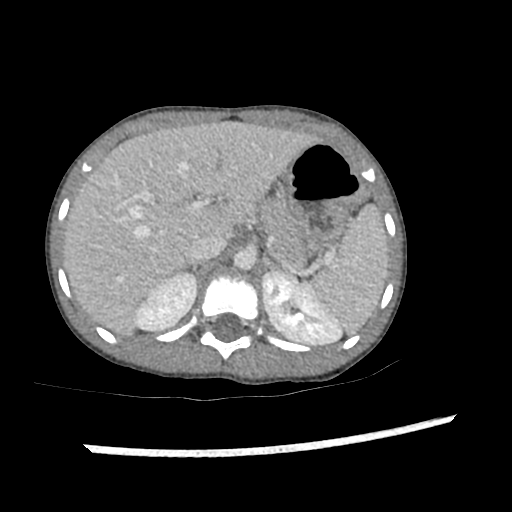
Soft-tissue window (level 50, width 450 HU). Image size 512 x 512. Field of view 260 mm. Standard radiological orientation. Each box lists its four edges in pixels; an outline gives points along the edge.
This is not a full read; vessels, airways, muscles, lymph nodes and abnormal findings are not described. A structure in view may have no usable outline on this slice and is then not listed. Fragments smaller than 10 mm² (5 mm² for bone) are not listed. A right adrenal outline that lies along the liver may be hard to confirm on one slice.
Pediatric CT, axial slice, female aged 5, IV contrast given.
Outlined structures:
[{"structure": "spinal canal", "location": ["left=212, top=313, right=243, bottom=341"]},
{"structure": "liver", "location": ["outline (216, 121) (302, 131) (322, 138) (303, 147) (289, 161) (262, 196) (253, 222) (238, 223) (225, 237) (204, 237) (188, 245) (187, 255) (191, 264) (164, 276) (145, 292) (133, 315) (136, 329) (131, 335) (104, 328) (90, 318) (76, 301) (62, 260) (66, 221) (79, 189) (97, 164) (129, 138) (155, 130)"], "area": "74.4 cm²"},
{"structure": "spleen", "location": ["outline (369, 203) (377, 206) (383, 220) (387, 239) (387, 274) (374, 310) (360, 329) (348, 335) (332, 307) (320, 299) (310, 283) (322, 270) (336, 265) (338, 248) (344, 235) (358, 212)"], "area": "15.1 cm²"},
{"structure": "stomach", "location": ["outline (317, 142) (331, 144) (343, 152) (366, 185) (370, 199) (354, 214) (338, 241) (312, 253) (277, 179) (301, 151)"], "area": "16.5 cm²"},
{"structure": "pancreas", "location": ["outline (270, 196) (281, 198) (296, 219) (303, 235) (308, 254) (308, 263) (305, 266) (291, 263) (280, 256) (275, 249) (271, 235) (260, 225) (258, 218) (260, 203) (264, 198)"], "area": "5.5 cm²"},
{"structure": "right kidney", "location": ["outline (181, 270) (190, 271) (195, 276) (197, 282) (197, 294) (188, 312) (178, 322) (162, 330) (150, 331) (139, 328) (135, 323) (135, 315) (142, 299) (161, 280)"], "area": "6.7 cm²"},
{"structure": "left kidney", "location": ["outline (270, 270) (283, 270) (306, 281) (316, 297) (327, 305) (336, 317) (343, 332) (342, 336) (337, 341) (321, 345) (306, 345) (282, 336) (270, 320) (262, 297) (261, 278)"], "area": "10.6 cm²"},
{"structure": "bones", "location": ["left=58, top=199, right=69, bottom=219", "left=58, top=269, right=70, bottom=296", "left=82, top=163, right=91, bottom=171", "left=96, top=327, right=115, bottom=343", "outline (194, 316) (196, 318) (196, 322) (178, 338) (171, 341) (162, 341) (157, 338) (162, 334) (184, 326) (189, 323)", "outline (208, 331) (216, 339) (225, 343) (239, 339) (242, 336) (247, 336) (249, 337) (250, 344) (245, 348) (237, 348) (233, 350) (226, 358) (224, 358) (216, 348) (201, 342) (200, 340) (202, 336)", "left=202, top=277, right=257, bottom=319", "left=268, top=336, right=309, bottom=351", "left=343, top=335, right=359, bottom=348", "left=362, top=168, right=374, bottom=181", "left=381, top=284, right=392, bottom=307", "left=385, top=214, right=395, bottom=235"]},
{"structure": "skin surface", "location": ["outline (260, 105) (304, 108) (336, 120) (359, 139) (387, 176) (403, 220) (407, 258) (403, 292) (386, 332) (349, 369) (331, 379) (311, 383) (245, 385) (222, 379) (172, 378) (131, 369) (102, 357) (70, 329) (56, 304) (48, 277) (48, 215) (68, 168) (103, 132) (142, 110) (162, 106)"]}]